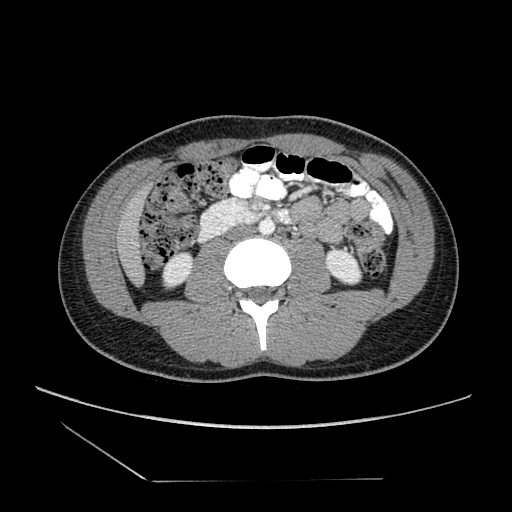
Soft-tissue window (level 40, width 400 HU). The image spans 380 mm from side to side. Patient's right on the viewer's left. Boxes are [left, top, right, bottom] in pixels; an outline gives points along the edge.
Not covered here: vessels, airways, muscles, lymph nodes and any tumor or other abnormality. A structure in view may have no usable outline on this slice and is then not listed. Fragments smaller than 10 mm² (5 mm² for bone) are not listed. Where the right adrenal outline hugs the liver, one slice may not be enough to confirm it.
CT, axial slice, boy aged 15, IV and oral contrast given.
On this slice:
Liver at outline 151,180 154,181 145,198 137,223 137,239 144,280 141,286 136,286 130,280 122,265 116,238 120,220 129,198 135,191. Large intestine: outline 224,156 231,156 237,162 237,169 227,182 227,195 194,211 192,215 198,221 196,236 174,250 160,269 148,272 140,244 140,223 156,179 182,162; [349, 222, 386, 277]. The right kidney is at [163, 252, 192, 287]. Duodenum: outline 228,198 247,200 252,206 260,210 287,208 292,224 282,225 277,223 270,216 265,215 253,223 232,226 209,239 199,242 198,233 203,212 216,202. Small intestine: outline 258,143 299,156 328,158 351,167 385,200 393,221 391,232 384,232 372,221 359,219 348,225 344,242 339,245 303,235 294,222 291,206 309,195 317,195 325,204 341,197 330,187 316,183 287,180 284,183 287,195 275,202 232,194 229,184 240,168 240,152. Left kidney: [326, 249, 361, 284]. The skeleton is at outline 245,240 271,242 284,249 289,258 291,270 280,284 239,287 228,279 224,272 226,258 237,244; outline 243,300 250,300 258,306 261,306 273,300 277,302 276,310 267,318 264,348 260,346 260,339 253,318 242,308 240,304. Outer skin contour: outline 222,115 327,118 384,140 418,168 447,213 455,237 459,266 449,316 424,350 393,369 351,379 295,381 262,376 224,383 192,383 124,367 98,353 80,336 66,313 58,283 60,244 78,200 113,160 137,143 184,122.